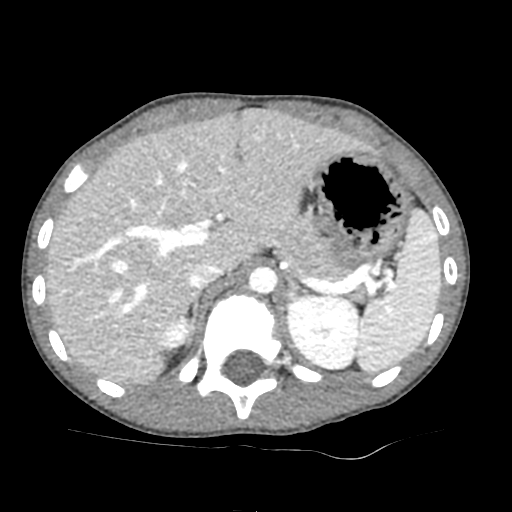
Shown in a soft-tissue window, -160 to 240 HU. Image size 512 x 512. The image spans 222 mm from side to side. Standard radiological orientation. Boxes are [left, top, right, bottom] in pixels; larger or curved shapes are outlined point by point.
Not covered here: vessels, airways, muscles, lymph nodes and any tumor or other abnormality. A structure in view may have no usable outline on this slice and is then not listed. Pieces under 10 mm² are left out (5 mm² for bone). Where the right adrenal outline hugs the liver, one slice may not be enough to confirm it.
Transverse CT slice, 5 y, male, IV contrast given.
Structures:
- Liver: outline 250,108 283,112 317,126 355,136 380,154 349,151 327,158 306,181 299,208 288,230 235,267 227,269 206,262 192,265 187,282 194,290 157,339 157,345 165,353 167,367 155,381 128,385 83,368 64,344 48,300 48,259 62,211 103,161 121,146 162,130
- Right kidney: [159, 316, 189, 347]
- Right adrenal gland: [181, 291, 199, 349]
- Spinal canal: [224, 351, 263, 386]
- Pancreas: outline 299,216 306,218 321,235 329,239 332,243 334,255 349,266 351,271 343,279 332,281 320,276 296,277 290,270 290,263 280,257 280,244; [347, 284, 365, 303]
- Left adrenal gland: [286, 277, 308, 300]
- Left kidney: outline 302,295 343,299 355,306 359,321 358,337 354,357 347,366 340,369 321,367 304,357 297,348 289,330 288,313 293,300
- Stomach: outline 346,153 379,156 401,184 409,204 405,225 393,252 365,261 355,268 335,253 332,239 334,222 318,199 314,184 316,171 326,160
- Small intestine: [314, 215, 333, 235]
- Spleen: outline 416,208 429,216 437,236 440,259 437,302 425,334 406,358 379,371 365,371 357,357 363,314 371,302 384,299 397,284 398,266 410,218
- Bones: [32, 276, 45, 304]; [37, 219, 53, 248]; [49, 330, 68, 360]; [64, 165, 87, 191]; [97, 379, 124, 397]; [179, 358, 198, 382]; outline 234,295 253,297 265,305 274,320 271,337 280,343 271,362 250,349 239,348 230,352 220,364 220,374 240,387 247,387 260,379 272,378 276,381 273,389 254,400 250,412 243,419 238,417 234,403 226,393 212,390 202,395 197,387 207,369 203,340 208,319 220,301; [293, 365, 321, 382]; [372, 366, 400, 386]; [427, 314, 443, 343]; [433, 207, 449, 235]; [443, 257, 457, 284]
- Skin surface: outline 190,92 293,94 344,100 378,117 411,145 436,173 453,200 465,231 469,255 468,290 459,323 444,353 424,378 404,395 382,407 293,435 179,439 142,433 114,421 72,393 46,365 30,335 21,292 24,243 42,194 64,162 104,129 151,101